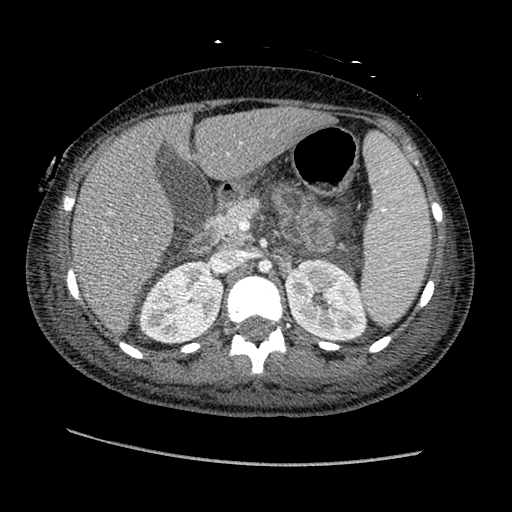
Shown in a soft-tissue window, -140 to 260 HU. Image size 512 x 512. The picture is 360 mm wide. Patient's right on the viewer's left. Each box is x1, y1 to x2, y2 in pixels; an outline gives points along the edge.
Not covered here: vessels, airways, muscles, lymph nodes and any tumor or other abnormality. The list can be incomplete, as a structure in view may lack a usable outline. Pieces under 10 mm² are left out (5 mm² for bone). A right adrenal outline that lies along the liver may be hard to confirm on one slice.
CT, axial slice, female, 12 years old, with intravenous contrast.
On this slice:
Spinal canal at x1=240 y1=315 x2=272 y2=340. Liver at outline [270, 108, 318, 110, 333, 114, 339, 120, 311, 130, 253, 171, 230, 178, 212, 175, 170, 141, 163, 140, 154, 154, 153, 172, 173, 216, 173, 235, 137, 295, 128, 330, 123, 334, 110, 331, 86, 301, 72, 254, 78, 196, 94, 162, 117, 136, 155, 116, 190, 111, 196, 124, 223, 114]. Gallbladder: outline [163, 142, 170, 144, 183, 158, 189, 160, 207, 181, 213, 200, 213, 214, 208, 223, 199, 230, 182, 225, 170, 206, 156, 169, 158, 151]. The spleen is at outline [375, 129, 389, 138, 417, 175, 427, 201, 432, 232, 428, 264, 421, 285, 406, 312, 389, 329, 379, 326, 371, 318, 360, 292, 364, 227, 372, 209, 364, 145, 367, 135]. Stomach at outline [327, 127, 343, 128, 351, 134, 356, 143, 355, 164, 348, 182, 339, 191, 329, 194, 320, 193, 305, 186, 298, 176, 293, 158, 294, 149, 306, 136]. Pancreas: outline [251, 197, 257, 198, 258, 202, 257, 207, 254, 211, 243, 218, 235, 226, 223, 229, 220, 225, 223, 214, 234, 204]; x1=338 y1=242 x2=347 y2=252. Duodenum: outline [214, 219, 218, 220, 219, 222, 221, 230, 219, 239, 215, 245, 208, 251, 204, 253, 195, 253, 190, 248, 191, 242]; x1=215 y1=181 x2=243 y2=212. The small intestine is at outline [280, 183, 296, 186, 305, 194, 313, 195, 321, 204, 331, 204, 335, 208, 337, 221, 332, 225, 335, 243, 327, 252, 314, 252, 282, 235, 278, 226, 278, 215, 270, 200, 272, 188]. Right kidney at outline [194, 261, 206, 263, 211, 275, 221, 282, 221, 302, 213, 321, 200, 334, 183, 341, 169, 342, 150, 337, 140, 326, 140, 313, 148, 294, 167, 272]. Left kidney at outline [305, 260, 330, 262, 346, 272, 355, 282, 365, 324, 363, 330, 354, 338, 342, 341, 318, 335, 303, 328, 294, 318, 286, 300, 284, 283, 288, 274]. Skeleton: x1=64 y1=197 x2=73 y2=210; x1=67 y1=270 x2=78 y2=297; x1=120 y1=342 x2=142 y2=358; x1=181 y1=343 x2=199 y2=352; x1=227 y1=276 x2=282 y2=322; outline [277, 329, 282, 334, 285, 350, 283, 352, 279, 350, 271, 351, 263, 362, 261, 372, 255, 373, 252, 371, 252, 362, 246, 354, 230, 353, 232, 340, 235, 335, 241, 336, 244, 338, 245, 341, 253, 344, 258, 348, 268, 339, 269, 335]; x1=319 y1=341 x2=338 y2=350; x1=370 y1=336 x2=390 y2=352; outline [430, 281, 433, 283, 433, 292, 426, 304, 422, 306, 420, 305, 421, 295, 426, 285]; x1=432 y1=203 x2=442 y2=221. Outer skin contour at outline [240, 65, 312, 70, 335, 76, 380, 96, 422, 130, 453, 179, 473, 248, 475, 271, 471, 302, 461, 329, 444, 355, 418, 381, 395, 395, 351, 411, 311, 417, 222, 417, 161, 407, 125, 397, 83, 375, 51, 345, 34, 317, 26, 287, 26, 250, 40, 201, 48, 193, 48, 183, 63, 152, 107, 112, 157, 82, 194, 70].